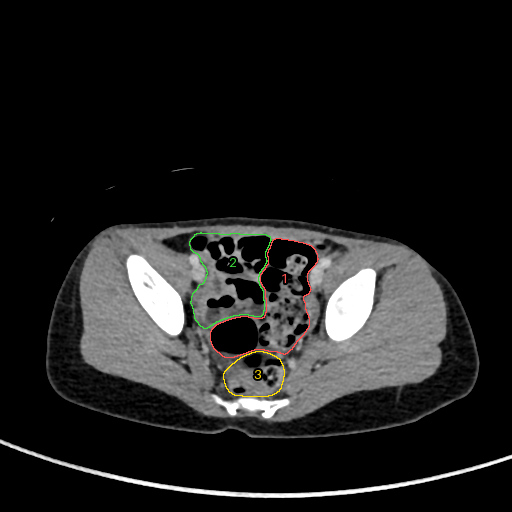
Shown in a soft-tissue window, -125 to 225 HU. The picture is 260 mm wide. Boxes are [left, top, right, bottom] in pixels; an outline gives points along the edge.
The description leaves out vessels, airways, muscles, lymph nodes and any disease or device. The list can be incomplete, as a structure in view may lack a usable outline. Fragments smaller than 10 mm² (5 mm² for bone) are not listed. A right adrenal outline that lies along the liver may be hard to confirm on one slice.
Pediatric CT, axial slice, female aged 4, with contrast.
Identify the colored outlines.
1: large intestine
2: small intestine
3: rectum
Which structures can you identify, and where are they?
Small intestine at outline 200,232 270,236 265,252 267,261 258,277 264,300 261,316 234,315 207,328 195,320 191,296 204,281 207,272 199,256 190,249 189,241. The large intestine is at outline 275,238 309,244 317,253 317,262 307,274 311,289 303,297 309,326 285,354 255,349 234,357 224,357 213,348 210,331 216,324 231,318 264,316 266,299 260,274 268,263 267,252. The rectum is at [223, 351, 284, 396]. Bones: outline 132,255 142,257 180,297 183,309 183,325 178,333 174,335 162,329 146,311 134,293 127,268 127,261; outline 215,397 229,404 236,403 243,398 255,399 260,402 264,400 270,402 287,400 288,402 285,405 277,408 269,417 264,417 262,415 264,412 263,409 257,408 251,410 244,407 240,403 235,409 235,413 231,414 223,404 219,403 216,400; outline 367,268 375,273 373,301 369,315 362,326 348,338 334,340 329,336 325,326 325,314 329,299 341,284. Skin surface: outline 235,217 320,224 391,238 416,251 449,282 469,320 478,354 478,372 470,390 454,403 406,425 318,439 259,439 238,433 205,434 162,429 86,409 64,399 54,390 45,362 52,309 72,262 94,236 118,224.